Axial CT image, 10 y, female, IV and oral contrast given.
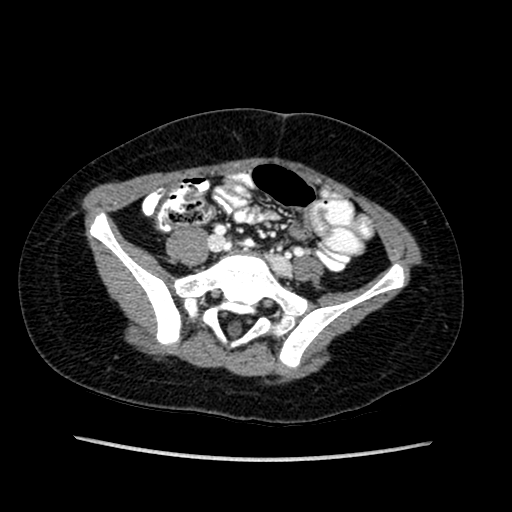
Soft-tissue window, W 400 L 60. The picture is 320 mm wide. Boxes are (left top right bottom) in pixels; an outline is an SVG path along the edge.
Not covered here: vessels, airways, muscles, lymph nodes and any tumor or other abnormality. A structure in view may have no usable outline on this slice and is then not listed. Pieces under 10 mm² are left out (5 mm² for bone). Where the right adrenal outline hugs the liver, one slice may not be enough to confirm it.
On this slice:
[{"structure": "large bowel", "location": ["outline M185 176H205L207 178L210 187L205 198L215 207L216 213L209 222L204 224L181 225L169 232L158 231L154 226V220L144 215L141 208L142 201L152 191Z", "outline M264 162H271L289 168L308 179L316 187L317 198L307 210V216L313 230L308 239L297 241L288 232L291 224L302 217V213L284 208L257 189L252 183V167L255 164Z"]},
{"structure": "small bowel", "location": ["outline M244 170L248 171V177L252 185V188L248 191L251 195L249 204L251 206L255 205L260 208L270 209L278 214L280 219L272 221L263 220L254 224H239L213 200V188L221 184L226 175Z", "(236 236 259 247)", "outline M321 188L333 190L346 197L357 213L366 214L371 218L374 226V234L364 243L363 253L358 256L353 255L340 271H332L327 268L314 252L316 244L322 239L314 231L309 210L320 199Z"]},
{"structure": "bone", "location": ["outline M101 213L105 215L111 232L122 250L140 267L159 278L165 284L180 317L179 336L174 342L164 344L158 340L155 312L145 290L123 262L104 243L90 233V228L96 216Z", "outline M234 255L259 258L281 287L306 301L304 312L293 317L292 327L284 333L279 335L275 327L282 322L286 313L275 299L267 296L251 305L252 312L239 313L218 308L217 322L225 341L203 319L207 310L219 307L228 300L220 288L208 289L195 297L196 311L194 315H190L185 306L186 298L176 292V280L205 271L222 259Z", "outline M261 317H264L269 321V328L265 332L256 335L245 342L233 346L232 343L242 338Z", "outline M395 264L399 265L403 270V282L400 287L386 290L364 299L335 317L308 344L296 366H289L280 359L284 342L310 312L322 307L338 305L355 299L374 286Z"]},
{"structure": "body surface (skin)", "location": ["outline M228 108L307 112L341 120L386 144L421 178L451 228L463 279V312L457 337L448 354L430 373L362 409L305 425H280L236 422L128 405L79 387L42 358L24 324L18 295V268L24 242L44 206L74 174L113 148L173 120Z"]}]